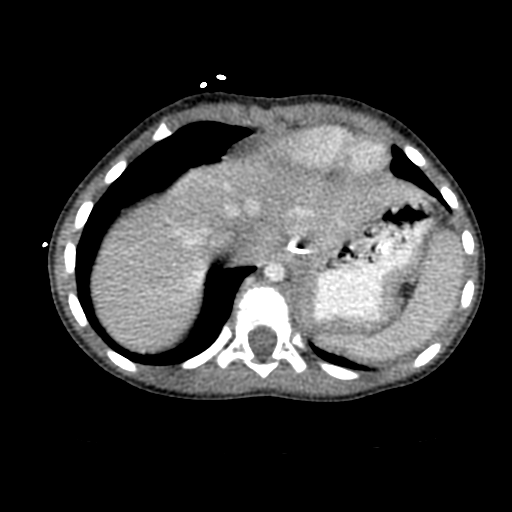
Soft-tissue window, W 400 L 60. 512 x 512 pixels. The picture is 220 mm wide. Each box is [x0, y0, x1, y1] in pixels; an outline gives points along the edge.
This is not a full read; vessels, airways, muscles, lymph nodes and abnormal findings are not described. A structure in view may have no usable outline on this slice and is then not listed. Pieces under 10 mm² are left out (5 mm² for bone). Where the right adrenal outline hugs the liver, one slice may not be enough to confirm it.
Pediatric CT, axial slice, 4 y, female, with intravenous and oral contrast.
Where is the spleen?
Outline 440,229 454,231 461,240 462,278 450,312 424,342 403,354 377,360 346,353 317,341 318,333 368,336 394,324 412,299 430,243; 11.9 cm².
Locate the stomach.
Outline 411,198 431,202 436,210 436,220 412,279 397,286 398,304 393,319 372,331 315,331 302,326 296,312 288,243 294,239 306,239 331,244 381,208; 24.1 cm².
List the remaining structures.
Spinal canal: [247, 327, 276, 356]
Right lung: outline 198,122 236,126 246,133 232,141 216,159 189,165 159,187 119,207 106,221 87,271 89,306 101,332 85,311 78,290 76,255 86,223 94,207 133,162 180,129; outline 237,268 247,268 249,270 241,278 233,294 229,314 221,324 215,338 204,349 190,357 172,363 146,363 133,359 121,351 136,356 161,356 191,340 204,325 202,314 206,304 209,276 212,272 223,272; 17.2 cm²
Left lung: [313, 346, 363, 369]; outline 394,145 399,147 407,157 426,174 437,188 443,202 439,201 414,185 398,179 393,175 390,170 389,164 390,149; 3.1 cm²
Heart: outline 325,124 352,126 384,140 389,146 385,171 378,177 366,179 331,179 292,169 256,153 283,130; 10.3 cm²
Liver: outline 249,158 267,160 304,176 333,182 364,183 397,178 419,189 423,195 392,199 330,241 306,236 287,237 248,263 234,262 230,255 220,254 210,262 205,272 195,317 176,340 151,351 137,350 121,343 103,323 92,292 95,263 113,226 126,214 167,192 190,170; 52.0 cm²
Bones: [64, 242, 75, 273]; [68, 293, 86, 325]; [75, 201, 92, 228]; [105, 161, 125, 183]; [108, 351, 135, 371]; [153, 123, 170, 139]; outline 225,326 229,329 231,335 215,354 196,367 186,368 183,366 185,362 208,349 220,336; outline 262,286 273,288 284,299 287,306 287,320 291,329 289,342 291,343 294,336 298,334 302,344 302,346 292,344 305,364 305,368 300,372 297,372 285,358 276,359 272,356 277,344 277,334 265,324 258,324 247,333 248,345 253,354 251,362 256,364 277,362 277,365 265,377 240,358 231,360 225,367 221,367 217,361 220,353 236,337 235,327 240,309 238,305 244,294 249,289; [321, 364, 356, 379]; [405, 146, 425, 165]; [414, 343, 439, 366]; [441, 186, 457, 208]; [461, 280, 474, 307]; [462, 230, 474, 253]
Skin surface: outline 202,92 257,96 327,94 351,98 397,119 437,158 473,211 481,233 485,262 483,290 475,315 455,349 437,368 407,385 343,401 278,397 198,400 161,395 137,387 102,367 76,342 58,313 48,272 50,239 65,204 96,164 137,125 165,106